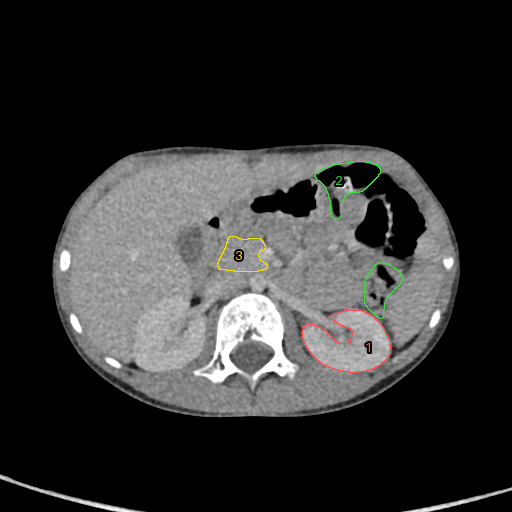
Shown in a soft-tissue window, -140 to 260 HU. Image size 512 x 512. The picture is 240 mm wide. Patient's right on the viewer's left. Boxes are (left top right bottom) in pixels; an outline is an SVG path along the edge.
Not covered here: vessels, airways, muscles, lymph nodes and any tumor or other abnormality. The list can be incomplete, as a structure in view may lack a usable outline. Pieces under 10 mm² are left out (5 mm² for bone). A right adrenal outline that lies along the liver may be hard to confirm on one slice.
Axial CT image, 7-year-old boy, with contrast.
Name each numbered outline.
1: left kidney
2: large intestine
3: pancreas
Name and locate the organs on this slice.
- Spinal canal: (234 341 266 370)
- Liver: outline M208 160H236L247 165L268 160L325 164L310 173L261 188L203 220L194 217L180 220L172 230L171 239L175 253L186 269L190 291L168 295L149 306L135 325L129 360H118L92 339L74 304L71 261L78 234L96 204L133 174L167 164Z
- Gallbladder: (174 219 205 266)
- Spleen: outline M427 233L435 237L440 253L441 271L437 294L427 318L419 330L404 344L397 346L394 332L386 318V303L412 270L420 240Z
- Stomach: outline M301 178L317 181L325 191L329 210L325 221L301 222L259 235L243 237L233 231L224 220L223 211L233 204Z
- Pancreas: (217 236 267 271)
- Duodenum: outline M215 214L221 218L223 223L225 231V241L221 252L215 262V269L212 276L209 280L205 282H200L198 280L197 272L202 262L207 244L206 222L212 215Z; (270 268 301 293)
- Small intestine: outline M384 172L415 197L425 217L427 230L420 236L412 260L403 269L384 261L375 262L363 279L361 298L355 305L326 311L309 304L299 294L303 275L287 266L290 259L272 247L266 237L301 224L321 225L330 220L338 221L343 215L346 198L366 190Z
- Large intestine: outline M353 161H366L376 164L380 168V173L365 189L359 192L348 193L344 197L341 202V216L335 219L330 213V201L326 189L314 175L317 171L327 166Z; (364 262 402 318)
- Right kidney: outline M178 295L185 297L189 302L186 312L189 319L197 316L205 317L203 345L197 355L181 367L166 371L144 369L135 362L133 356L138 322L152 306Z
- Left kidney: outline M344 310H362L373 316L383 327L389 339L390 349L387 358L378 366L358 372L334 369L319 362L306 347L301 332L302 327L308 323L323 328L337 342L346 343L351 337V330L336 323L330 317Z
- Bones: (60 251 69 270); (70 314 81 332); (106 358 118 365); outline M244 294H259L275 306L283 326L281 350L285 358L294 365L291 376L287 372L281 376L272 370L263 372L253 379L252 377L274 356L275 351L265 342L251 338L237 343L228 354L230 361L241 372L235 371L216 382L194 373L196 370H202L214 357L218 321L222 310L233 299Z; (430 311 439 327); (444 259 451 266)
- Skin surface: outline M293 144H347L390 151L415 169L442 206L457 243L459 280L449 320L429 353L396 383L365 401L336 411L293 417H206L168 411L128 395L96 373L77 352L64 329L52 282L56 241L78 196L113 163L141 151L176 146L257 148Z